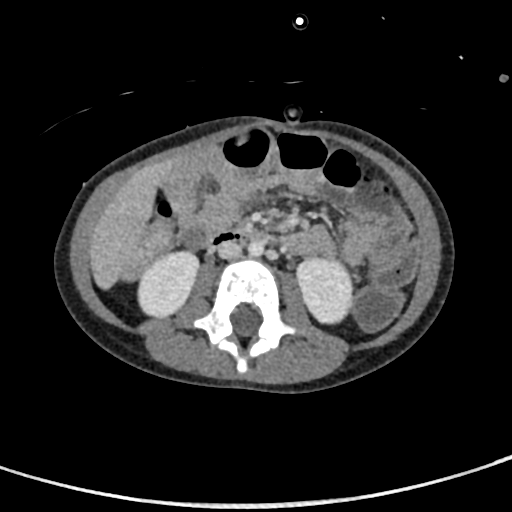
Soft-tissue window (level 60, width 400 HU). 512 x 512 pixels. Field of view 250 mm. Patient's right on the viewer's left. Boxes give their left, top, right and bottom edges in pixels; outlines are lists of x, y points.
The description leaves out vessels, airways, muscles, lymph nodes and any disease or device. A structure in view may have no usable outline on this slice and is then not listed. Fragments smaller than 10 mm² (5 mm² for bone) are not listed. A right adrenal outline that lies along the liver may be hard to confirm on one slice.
Axial CT, 3 y, male, contrast given.
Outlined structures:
| Label | Position |
|---|---|
| Liver | outline (168, 159) (171, 162) (155, 181) (155, 195) (132, 251) (116, 280) (108, 287) (101, 287) (93, 276) (90, 263) (91, 239) (97, 224) (129, 176) (144, 166) |
| Large intestine | outline (162, 198) (169, 202) (174, 213) (174, 246) (169, 251) (154, 259) (143, 270) (136, 281) (126, 281) (121, 278) (121, 272) (142, 235) (147, 215) (152, 206); outline (254, 123) (264, 124) (275, 133) (308, 133) (322, 137) (328, 145) (325, 163) (320, 168) (309, 170) (281, 169) (274, 163) (249, 169) (228, 164) (221, 152) (224, 142) (243, 127); outline (415, 237) (420, 242) (419, 260) (413, 279) (403, 289) (405, 298) (400, 311) (390, 323) (378, 331) (369, 332) (362, 329) (354, 319) (351, 310) (356, 294) (366, 284) (374, 269) (397, 258) |
| Right kidney | outline (176, 251) (191, 252) (199, 260) (199, 268) (187, 299) (177, 311) (167, 317) (149, 315) (142, 310) (138, 301) (138, 288) (142, 275) (145, 269) (155, 260) |
| Small intestine | outline (208, 144) (216, 144) (221, 159) (237, 170) (256, 170) (269, 165) (283, 171) (319, 170) (325, 166) (335, 147) (349, 148) (385, 179) (411, 221) (413, 234) (398, 255) (372, 268) (357, 268) (326, 255) (293, 255) (278, 243) (279, 235) (303, 232) (316, 223) (322, 223) (339, 244) (344, 237) (348, 214) (330, 201) (280, 185) (249, 200) (238, 225) (212, 235) (206, 247) (197, 252) (184, 249) (176, 244) (174, 209) (158, 191) (156, 183) (160, 174) (173, 162) (173, 155) |
| Duodenum | outline (230, 229) (238, 230) (247, 234) (265, 233) (268, 235) (268, 237) (264, 240) (253, 239) (244, 246) (240, 245) (234, 240) (226, 241) (215, 246) (210, 245) (209, 241) (216, 234) |
| Left kidney | outline (313, 256) (336, 260) (348, 272) (352, 287) (352, 299) (346, 316) (338, 323) (327, 324) (318, 321) (308, 309) (300, 291) (296, 268) (301, 261) |
| Bones | outline (246, 260) (258, 262) (271, 274) (277, 290) (279, 319) (292, 330) (283, 334) (274, 347) (257, 355) (250, 351) (259, 339) (263, 316) (255, 303) (242, 301) (229, 315) (231, 332) (226, 338) (235, 345) (236, 354) (213, 343) (208, 333) (195, 324) (197, 320) (207, 316) (214, 307) (226, 268); left=238, top=359, right=245, bottom=371 |
| Skin surface | outline (233, 116) (269, 118) (283, 124) (327, 120) (354, 126) (398, 150) (437, 193) (453, 236) (453, 272) (449, 289) (427, 330) (386, 365) (341, 385) (307, 393) (270, 393) (193, 385) (154, 375) (115, 357) (93, 341) (68, 311) (56, 283) (54, 251) (64, 219) (84, 183) (109, 162) (137, 146) (193, 124) |